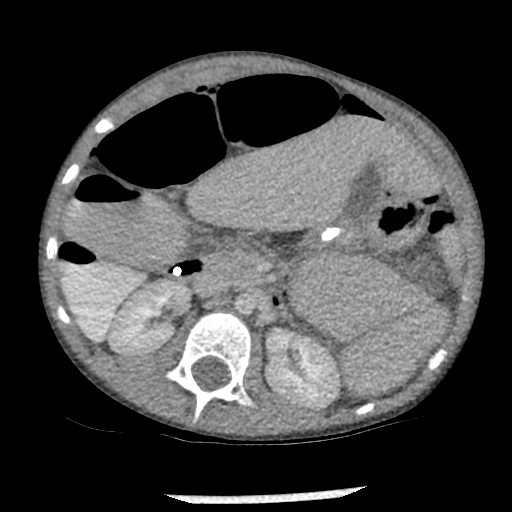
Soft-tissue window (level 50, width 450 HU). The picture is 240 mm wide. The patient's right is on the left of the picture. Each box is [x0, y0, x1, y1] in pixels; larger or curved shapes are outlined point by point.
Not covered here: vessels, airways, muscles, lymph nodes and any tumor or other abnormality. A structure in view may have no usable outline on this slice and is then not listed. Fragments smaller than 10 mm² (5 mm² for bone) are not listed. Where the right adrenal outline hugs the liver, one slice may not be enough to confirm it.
Transverse CT slice, male aged 5, with intravenous contrast.
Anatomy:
- Spinal canal: [193, 358, 227, 388]
- Liver: outline 348,116 373,120 400,133 432,168 440,188 417,196 386,185 381,161 367,157 356,168 337,215 310,226 291,230 231,227 204,221 188,210 188,191 218,166 299,138; [439, 226, 463, 286]
- Gallbladder: [341, 159, 382, 220]
- Stomach: outline 389,187 409,195 419,202 425,211 423,230 411,245 400,249 360,245 338,247 301,245 303,237 314,228 350,223 362,218 375,208 383,191
- Pancreas: [210, 250, 264, 286]
- Duodenum: outline 220,251 224,251 225,254 217,262 190,281 182,281 171,277 167,277 162,273 162,267 172,260; [264, 289, 285, 313]
- Small intestine: outline 436,193 443,195 455,217 455,220 442,227 437,235 439,254 447,274 460,291 457,304 453,308 382,257 386,252 405,251 422,237 427,226 427,212 422,199
- Large intestine: outline 268,71 304,72 329,80 339,91 339,110 325,123 295,137 264,147 234,148 191,183 164,191 162,197 185,219 189,246 181,255 148,272 146,280 118,306 103,340 98,343 90,341 66,302 57,263 62,214 74,186 83,174 102,171 88,159 88,151 117,124 162,98 194,86; outline 324,252 350,252 374,258 432,294 451,313 451,322 444,335 407,380 389,393 364,397 348,392 340,372 345,347 309,324 290,303 287,293 290,270 302,259
- Right kidney: outline 159,279 181,282 190,291 189,301 180,314 173,315 169,308 163,307 159,315 150,317 147,321 149,327 159,322 170,321 174,328 173,333 163,345 146,353 115,352 109,346 107,339 119,309 136,291
- Left kidney: outline 272,327 284,328 305,336 330,353 340,381 339,392 332,402 325,407 314,409 295,403 272,389 265,376 268,361 266,333
- Bones: [46, 238, 56, 258]; [58, 307, 69, 322]; [62, 164, 78, 183]; [95, 119, 112, 132]; outline 215,313 231,314 243,324 249,334 249,357 242,378 242,387 250,399 250,404 241,405 236,399 226,400 214,396 206,402 196,417 196,394 169,378 167,374 179,365 191,330 202,318 with a hole 208,354 222,358 228,364 232,378 226,386 212,392 202,391 190,371 191,365 199,357; [357, 404, 373, 413]; [429, 350, 445, 369]
- Skin surface: outline 238,50 284,56 361,82 402,100 444,134 472,184 485,238 485,272 475,321 459,355 438,385 417,405 391,419 334,437 284,443 235,441 189,433 138,413 103,392 68,357 48,321 38,283 38,233 48,191 71,146 104,107 147,76 187,58